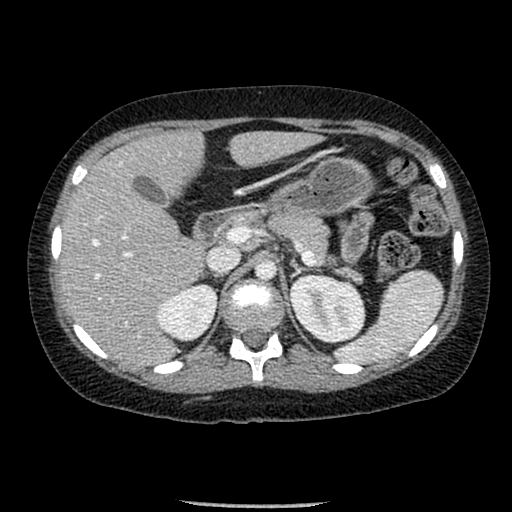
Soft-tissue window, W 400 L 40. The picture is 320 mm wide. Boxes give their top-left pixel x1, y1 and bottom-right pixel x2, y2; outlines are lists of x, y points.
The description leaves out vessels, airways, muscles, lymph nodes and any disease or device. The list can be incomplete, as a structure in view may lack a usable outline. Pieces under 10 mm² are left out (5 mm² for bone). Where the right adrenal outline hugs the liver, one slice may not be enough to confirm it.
Axial CT image, 11-year-old boy, IV contrast given.
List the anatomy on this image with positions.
Vertebral canal at x1=244 y1=330 x2=266 y2=347. The liver is at outline [180, 129, 197, 129, 203, 137, 203, 162, 191, 181, 174, 196, 156, 175, 139, 170, 129, 177, 129, 186, 141, 202, 166, 213, 182, 235, 200, 246, 202, 261, 196, 278, 164, 297, 153, 312, 157, 329, 175, 348, 174, 355, 156, 365, 139, 365, 124, 361, 105, 349, 73, 320, 68, 311, 60, 275, 66, 214, 84, 179, 107, 154, 137, 138]; x1=227 y1=131 x2=326 y2=167. Gallbladder at x1=130 y1=173 x2=169 y2=206. The spleen is at outline [414, 270, 432, 273, 442, 289, 439, 309, 422, 335, 406, 350, 383, 361, 358, 364, 345, 363, 336, 358, 333, 354, 335, 350, 359, 339, 374, 324, 388, 287, 401, 275]. Stomach: outline [336, 157, 350, 158, 361, 163, 370, 176, 371, 189, 358, 204, 336, 213, 315, 213, 294, 207, 273, 208, 270, 206, 270, 197, 279, 189, 306, 178, 318, 164]. Pancreas at outline [284, 211, 298, 212, 313, 216, 326, 224, 328, 227, 328, 243, 325, 259, 321, 265, 316, 255, 303, 244, 290, 238, 283, 238, 273, 233, 268, 228, 266, 222, 267, 216]; outline [339, 267, 349, 267, 359, 272, 362, 275, 363, 284, 359, 285, 347, 277, 341, 277, 337, 275, 334, 270]. Duodenum at outline [256, 202, 264, 204, 267, 207, 267, 210, 263, 213, 239, 219, 226, 225, 221, 230, 217, 242, 213, 245, 204, 247, 195, 239, 193, 235, 193, 227, 196, 218, 200, 214]. Small bowel at x1=339 y1=211 x2=374 y2=263. The large bowel is at x1=377 y1=230 x2=420 y2=279; x1=387 y1=158 x2=416 y2=182; x1=409 y1=184 x2=449 y2=235. Left adrenal at outline [291, 258, 295, 259, 297, 263, 302, 267, 318, 268, 321, 271, 303, 271, 292, 279, 290, 279, 289, 278, 293, 273, 293, 269, 290, 262]. The right kidney is at x1=157 y1=285 x2=216 y2=340. Left kidney at outline [305, 275, 324, 276, 342, 281, 352, 285, 358, 291, 364, 307, 364, 321, 358, 334, 344, 341, 329, 342, 319, 339, 304, 328, 294, 312, 290, 289, 296, 279]. The bone is at x1=52 y1=228 x2=61 y2=257; x1=72 y1=166 x2=86 y2=183; outline [75, 326, 79, 326, 88, 334, 105, 354, 104, 357, 98, 355, 84, 344, 76, 334, 74, 328]; x1=155 y1=361 x2=181 y2=373; outline [273, 335, 277, 336, 277, 340, 281, 346, 281, 352, 276, 357, 269, 357, 261, 367, 261, 379, 254, 379, 251, 364, 248, 361, 244, 359, 238, 359, 231, 354, 230, 349, 232, 343, 235, 339, 237, 339, 243, 344, 243, 346, 247, 350, 257, 353, 264, 350, 268, 346, 268, 341]; x1=234 y1=285 x2=269 y2=305; x1=334 y1=363 x2=360 y2=373; outline [432, 326, 436, 326, 434, 336, 422, 349, 413, 355, 410, 355, 410, 351, 418, 340]; x1=430 y1=165 x2=445 y2=187; x1=453 y1=232 x2=463 y2=262. The body surface (skin) is at outline [273, 84, 345, 88, 390, 100, 423, 122, 454, 157, 479, 206, 491, 271, 485, 321, 467, 369, 454, 385, 430, 399, 374, 413, 310, 421, 188, 423, 106, 407, 84, 398, 61, 378, 46, 356, 36, 333, 28, 295, 28, 239, 38, 202, 52, 172, 91, 125, 110, 111, 134, 100, 183, 90].